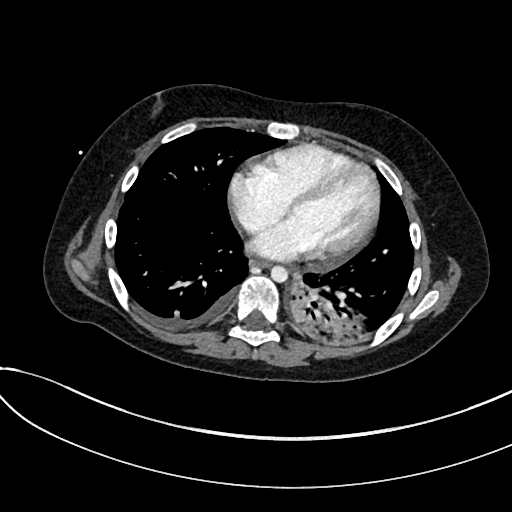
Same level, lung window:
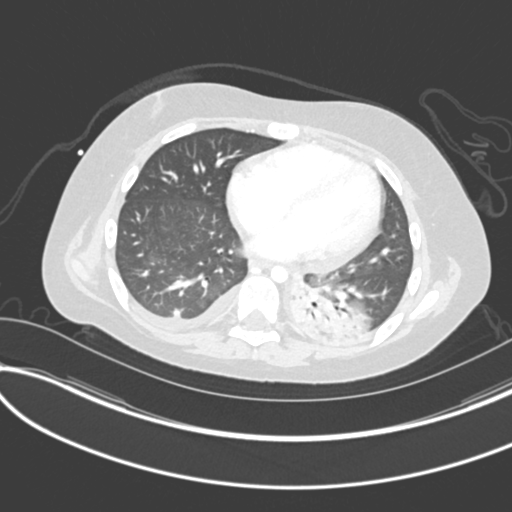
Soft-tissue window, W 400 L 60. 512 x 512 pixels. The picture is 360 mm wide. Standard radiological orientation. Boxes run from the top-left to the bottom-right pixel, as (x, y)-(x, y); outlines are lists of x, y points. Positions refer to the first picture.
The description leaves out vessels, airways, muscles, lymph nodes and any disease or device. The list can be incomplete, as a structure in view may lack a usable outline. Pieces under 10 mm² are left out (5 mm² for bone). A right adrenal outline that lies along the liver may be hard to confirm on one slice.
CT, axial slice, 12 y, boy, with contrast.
Structures:
- Spinal canal: (245, 310)-(265, 330)
- Right lung: outline (207, 128) (254, 132) (280, 140) (281, 144) (241, 161) (234, 168) (227, 185) (227, 212) (241, 241) (239, 251) (247, 259) (247, 274) (202, 313) (186, 318) (179, 309) (174, 309) (170, 316) (164, 317) (141, 305) (120, 276) (115, 258) (118, 214) (144, 163) (157, 149) with a hole (200, 273) (208, 282) (205, 288) (197, 281) (187, 288) (167, 289) (177, 279) (193, 279)
- Left lung: outline (379, 175) (399, 196) (405, 209) (413, 247) (413, 265) (405, 291) (392, 314) (378, 327) (369, 330) (365, 316) (346, 302) (345, 292) (329, 285) (312, 287) (304, 281) (304, 276) (308, 273) (322, 275) (334, 270) (364, 248) (374, 236) (381, 206)
- Heart: outline (294, 143) (318, 145) (347, 154) (368, 166) (379, 183) (379, 213) (373, 236) (359, 251) (327, 272) (300, 271) (272, 259) (245, 253) (244, 242) (230, 215) (227, 195) (238, 167) (249, 158)
- Esophagus: (249, 258)-(273, 270)
- Skeleton: (105, 220)-(116, 247); outline (110, 269) (113, 270) (120, 278) (126, 290) (127, 308) (125, 308) (120, 303) (114, 292) (108, 274); outline (133, 167) (137, 168) (136, 177) (130, 186) (123, 191) (122, 182) (126, 174); outline (184, 124) (193, 124) (194, 127) (189, 132) (186, 132) (168, 141) (162, 141) (165, 135) (177, 128) (180, 128); outline (236, 326) (238, 326) (244, 331) (261, 331) (265, 334) (274, 331) (279, 337) (279, 340) (276, 341) (270, 339) (267, 341) (263, 341) (257, 345) (253, 345) (241, 337) (230, 335) (231, 330); (238, 276)-(277, 322); (269, 123)-(297, 138); outline (400, 313) (402, 314) (402, 318) (396, 328) (382, 341) (375, 345) (372, 345) (375, 339) (376, 332) (379, 328) (389, 319); outline (377, 160) (381, 161) (393, 172) (399, 181) (401, 193) (398, 193) (395, 190) (379, 169) (376, 162); (408, 268)-(421, 294); (410, 223)-(420, 248); outline (435, 290) (437, 292) (436, 300) (429, 307) (421, 311) (413, 318) (411, 318) (410, 315) (420, 304) (425, 296) (429, 292)
- Outer skin contour: outline (186, 84) (228, 86) (293, 102) (364, 104) (389, 112) (410, 124) (445, 161) (479, 220) (489, 259) (487, 286) (480, 299) (444, 338) (416, 359) (367, 377) (319, 383) (247, 379) (183, 367) (140, 351) (95, 325) (64, 315) (48, 295) (43, 263) (56, 213) (74, 171) (85, 152) (127, 109) (156, 92)